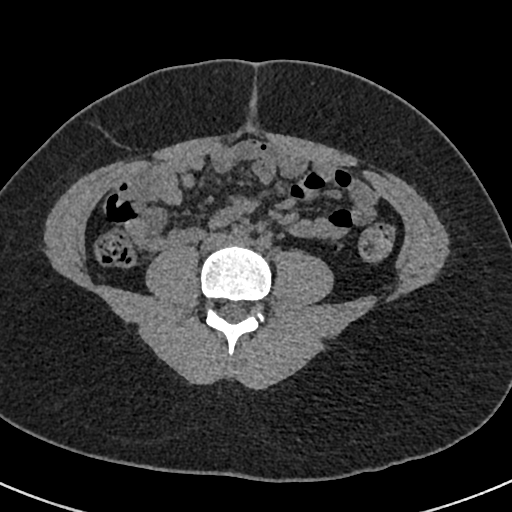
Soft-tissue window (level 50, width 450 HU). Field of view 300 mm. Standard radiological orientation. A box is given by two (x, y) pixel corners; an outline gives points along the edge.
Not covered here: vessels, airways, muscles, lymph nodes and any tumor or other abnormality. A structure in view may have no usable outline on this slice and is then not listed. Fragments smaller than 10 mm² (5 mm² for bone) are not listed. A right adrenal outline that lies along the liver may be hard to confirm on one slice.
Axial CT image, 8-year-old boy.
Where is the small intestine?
Outline (197, 154) (205, 155) (203, 167) (194, 172) (196, 182) (183, 191) (181, 204) (165, 212) (167, 220) (162, 230) (165, 234) (176, 226) (202, 228) (206, 232) (197, 244) (178, 244) (162, 250) (141, 249) (120, 224) (112, 224) (105, 219) (102, 209) (104, 198) (118, 182) (160, 162); outline (244, 139) (267, 142) (302, 158) (356, 175) (377, 194) (376, 219) (353, 227) (336, 240) (301, 238) (282, 229) (270, 216) (271, 206) (282, 199) (275, 195) (263, 199) (255, 210) (229, 225) (210, 230) (208, 218) (228, 202) (228, 194) (249, 196) (266, 186) (253, 171) (250, 159) (223, 173) (218, 173) (210, 161) (212, 152) (231, 148).
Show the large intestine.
At (93, 227)-(136, 267); (357, 220)-(396, 263).
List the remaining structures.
Skeleton: outline (231, 247) (250, 250) (260, 256) (267, 264) (270, 273) (270, 287) (263, 297) (256, 300) (233, 300) (226, 297) (208, 297) (202, 291) (201, 273) (204, 263) (215, 252); outline (209, 310) (214, 312) (217, 316) (229, 324) (237, 324) (249, 317) (253, 317) (258, 323) (258, 325) (254, 330) (242, 333) (237, 338) (234, 344) (233, 351) (230, 353) (228, 351) (228, 340) (225, 334) (222, 331) (212, 327) (206, 322); (257, 312)-(263, 321)
Outer skin contour: outline (222, 58) (303, 60) (334, 66) (367, 78) (404, 99) (432, 122) (461, 153) (482, 183) (511, 239) (511, 389) (510, 395) (489, 419) (461, 441) (433, 455) (378, 471) (328, 481) (270, 483) (117, 465) (67, 451) (1, 420) (1, 185) (67, 120) (102, 96) (161, 68)